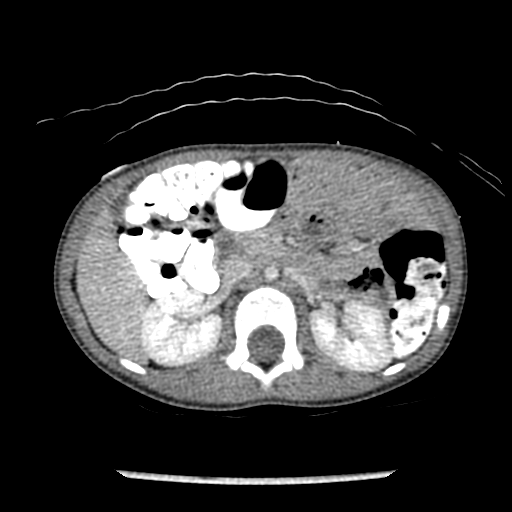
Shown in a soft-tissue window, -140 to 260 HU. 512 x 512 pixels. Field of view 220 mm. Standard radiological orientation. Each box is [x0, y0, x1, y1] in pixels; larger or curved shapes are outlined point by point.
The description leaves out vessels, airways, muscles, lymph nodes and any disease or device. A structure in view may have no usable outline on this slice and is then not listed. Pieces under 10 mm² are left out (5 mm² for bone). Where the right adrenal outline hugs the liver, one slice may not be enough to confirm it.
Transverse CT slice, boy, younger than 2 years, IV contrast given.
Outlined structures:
Vertebral canal: outline 261,327 272,328 276,330 282,337 281,351 279,355 272,360 261,360 257,358 250,348 250,337 258,328. The liver is at outline 103,206 107,207 114,247 129,259 144,285 147,305 138,334 147,359 144,363 130,360 104,343 92,327 80,299 77,284 80,249 90,222. The gallbladder is at [108, 191, 127, 217]. The duodenum is at [220, 240, 238, 258]; [291, 253, 314, 269]. The small bowel is at outline 273,156 314,157 397,176 438,205 443,228 402,224 379,238 374,245 377,260 389,278 386,289 387,327 377,307 357,300 334,303 318,299 314,278 307,271 315,265 315,257 311,253 298,251 275,256 264,238 234,235 220,241 212,227 189,224 225,179 241,171 249,176 256,164. The large bowel is at outline 263,156 268,159 254,164 249,175 242,169 226,177 187,223 190,228 209,228 216,236 218,290 206,294 191,287 150,297 147,285 129,256 116,244 112,232 112,221 125,216 131,187 148,174 176,164; outline 401,226 429,227 443,233 448,286 434,311 432,326 424,343 410,354 397,357 389,338 388,290 392,280 382,267 377,245. Right kidney at outline 192,289 199,290 204,295 192,319 198,322 213,313 221,318 217,343 207,356 198,361 178,366 163,365 151,359 144,350 141,340 142,320 154,300. Left kidney at outline 350,302 357,302 376,310 381,317 392,359 379,370 361,371 344,367 322,352 314,340 310,326 311,312 327,306 336,307 342,312 344,305. Bone: [120, 359, 145, 373]; outline 261,287 276,289 289,298 295,315 295,344 303,361 299,369 293,367 290,371 282,372 268,385 249,372 240,368 232,369 226,362 226,358 236,345 235,317 238,306 246,295 with a hole 262,324 274,325 283,334 285,340 283,361 267,374 247,361 249,355 246,345 247,337 253,329; [384, 363, 404, 375]; [436, 305, 449, 329]. The body surface (skin) is at outline 296,142 347,144 388,154 416,166 445,192 457,213 463,233 466,290 457,326 440,357 408,383 356,403 320,408 261,406 215,413 155,401 100,369 70,334 54,292 54,262 60,236 81,198 115,168 172,148 203,143.